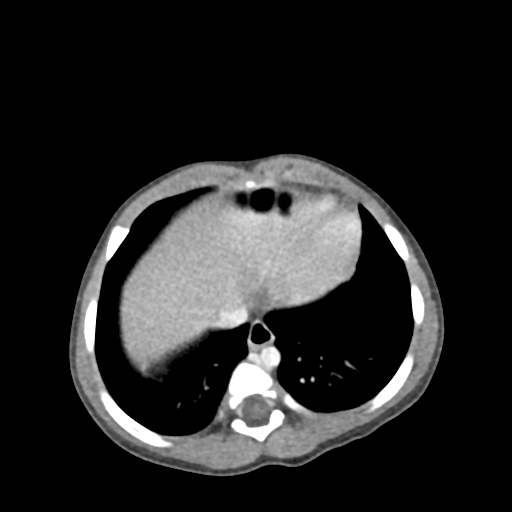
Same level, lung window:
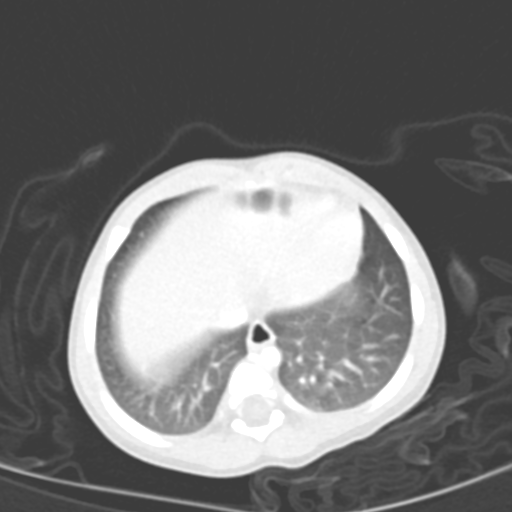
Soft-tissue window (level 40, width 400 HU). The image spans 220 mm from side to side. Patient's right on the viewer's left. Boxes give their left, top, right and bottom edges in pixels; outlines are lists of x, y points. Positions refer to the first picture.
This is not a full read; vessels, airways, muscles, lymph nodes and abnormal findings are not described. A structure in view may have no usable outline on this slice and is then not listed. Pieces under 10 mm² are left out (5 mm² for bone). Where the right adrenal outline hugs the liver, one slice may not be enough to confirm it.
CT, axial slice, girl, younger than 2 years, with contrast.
Outlined structures:
[{"structure": "right lung", "location": ["outline (176, 197) (186, 199) (167, 213) (129, 261) (117, 284) (111, 314) (114, 349) (139, 387) (155, 395) (170, 385) (192, 359) (221, 334) (245, 327) (246, 353) (231, 368) (213, 415) (204, 425) (186, 433) (163, 433) (134, 418) (110, 392) (96, 354) (96, 322) (106, 268) (132, 226) (152, 205) with a hole (206, 372) (212, 388) (203, 394) (200, 404) (191, 411) (190, 398) (196, 395) with a hole (182, 395) (182, 408) (178, 417) (177, 412) (171, 409) (171, 405)"]},
{"structure": "liver", "location": ["outline (191, 209) (216, 213) (223, 245) (256, 298) (248, 305) (224, 309) (203, 332) (152, 368) (141, 372) (129, 357) (122, 338) (122, 289) (128, 275) (162, 232) (178, 216)"]},
{"structure": "large bowel", "location": ["outline (243, 183) (282, 186) (308, 193) (310, 197) (290, 218) (246, 213) (226, 205) (213, 203) (207, 198) (208, 194) (215, 189)"]},
{"structure": "heart", "location": ["outline (324, 195) (345, 203) (359, 220) (361, 238) (354, 269) (345, 281) (314, 299) (291, 305) (272, 305) (258, 293) (232, 257) (222, 235) (220, 214) (230, 209) (251, 217) (290, 222) (310, 200)"]},
{"structure": "vertebral canal", "location": ["left=240, top=396, right=269, bottom=425"]},
{"structure": "esophagus", "location": ["left=247, top=319, right=274, bottom=352"]},
{"structure": "left lung", "location": ["outline (362, 210) (381, 229) (405, 269) (411, 306) (411, 334) (399, 364) (377, 392) (356, 405) (328, 411) (300, 401) (281, 383) (278, 370) (283, 354) (267, 319) (273, 314) (313, 310) (348, 292) (362, 257) with a hole (343, 357) (362, 373) (360, 375) (342, 365) (340, 360) with a hole (329, 369) (339, 371) (345, 378) (334, 378) (332, 388) (324, 386) with a hole (312, 373) (316, 376) (313, 385) (303, 387) (298, 383) (301, 375)"]},
{"structure": "bone", "location": ["left=84, top=299, right=96, bottom=351", "outline (102, 392) (106, 393) (126, 415) (169, 444) (163, 446) (152, 445) (141, 440) (127, 431) (112, 417) (106, 409) (101, 397)", "left=106, top=226, right=128, bottom=259", "outline (242, 363) (257, 365) (269, 376) (271, 379) (271, 385) (268, 389) (275, 392) (274, 397) (265, 396) (260, 393) (252, 393) (243, 397) (235, 407) (233, 408) (230, 406) (229, 401) (232, 396) (229, 391) (230, 383) (235, 370)", "outline (274, 410) (278, 410) (283, 414) (281, 423) (270, 431) (262, 440) (259, 440) (251, 435) (241, 433) (232, 426) (232, 423) (238, 419) (241, 420) (249, 428) (265, 426) (270, 422) (270, 416)", "left=285, top=395, right=299, bottom=408", "outline (408, 356) (410, 356) (412, 360) (411, 367) (407, 377) (400, 388) (388, 400) (379, 406) (372, 408) (374, 399) (393, 378)", "left=385, top=224, right=408, bottom=260", "left=412, top=285, right=424, bottom=323"]},
{"structure": "body surface (skin)", "location": ["outline (274, 154) (310, 156) (348, 172) (370, 188) (409, 231) (427, 261) (443, 312) (443, 341) (433, 374) (420, 396) (404, 411) (374, 431) (304, 463) (280, 464) (235, 475) (206, 475) (143, 459) (121, 447) (100, 428) (82, 402) (72, 377) (70, 332) (78, 294) (92, 255) (120, 208) (139, 190) (166, 173) (196, 162) (240, 161)"]}]